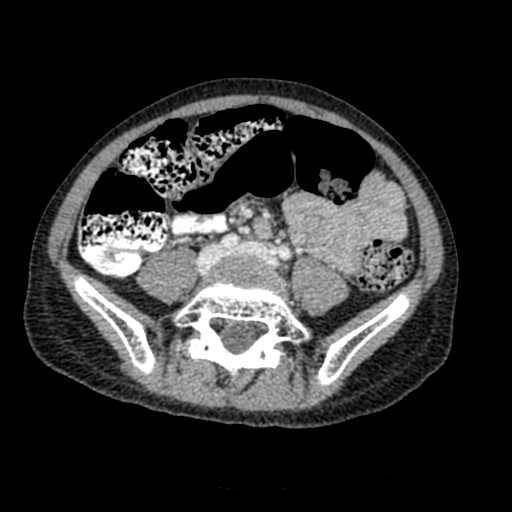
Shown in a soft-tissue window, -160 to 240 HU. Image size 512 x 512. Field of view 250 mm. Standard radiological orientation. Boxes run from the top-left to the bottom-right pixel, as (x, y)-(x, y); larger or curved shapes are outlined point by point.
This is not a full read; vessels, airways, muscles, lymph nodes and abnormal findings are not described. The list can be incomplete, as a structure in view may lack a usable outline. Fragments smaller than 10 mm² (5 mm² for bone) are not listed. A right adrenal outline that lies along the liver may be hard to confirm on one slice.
Transverse CT slice, female, 7 years old, with intravenous and oral contrast.
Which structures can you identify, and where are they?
| Structure | Location |
|---|---|
| Small intestine | outline (375, 169) (390, 178) (403, 192) (407, 230) (399, 241) (378, 238) (367, 243) (361, 251) (360, 268) (355, 275) (344, 273) (299, 248) (292, 239) (287, 219) (277, 213) (252, 219) (220, 233) (173, 235) (170, 232) (175, 216) (218, 216) (242, 200) (277, 199) (293, 188) (327, 204) (344, 206) (356, 198); about 22.9 cm² on this slice |
| Large intestine | outline (246, 103) (293, 110) (347, 127) (365, 137) (373, 146) (375, 162) (357, 194) (344, 203) (334, 204) (292, 184) (273, 197) (242, 195) (218, 213) (176, 210) (169, 217) (165, 243) (158, 249) (145, 251) (140, 266) (129, 275) (107, 276) (90, 267) (78, 248) (78, 218) (92, 186) (112, 158) (162, 120); (360, 240)-(415, 291); about 71.4 cm² on this slice |
| Skeleton | outline (81, 277) (104, 298) (141, 325) (145, 334) (145, 340) (154, 358) (152, 367) (147, 373) (134, 364) (123, 340) (112, 325) (78, 293) (75, 283); outline (219, 283) (243, 290) (261, 290) (279, 297) (308, 333) (308, 339) (285, 339) (275, 343) (272, 348) (280, 354) (274, 367) (239, 367) (233, 373) (213, 360) (193, 358) (188, 350) (190, 340) (198, 340) (201, 334) (191, 324) (176, 323) (175, 318) (202, 290) with a hole (214, 316) (232, 321) (263, 321) (269, 331) (244, 353) (233, 355) (225, 352) (218, 336) (208, 325) (208, 320); outline (401, 294) (407, 300) (407, 307) (404, 312) (382, 327) (359, 347) (335, 379) (326, 384) (322, 383) (319, 378) (319, 371) (325, 361) (330, 346) (382, 312) |
| Outer skin contour | outline (229, 77) (299, 82) (344, 100) (403, 146) (425, 173) (443, 205) (458, 259) (457, 304) (451, 347) (432, 375) (385, 409) (333, 425) (304, 429) (253, 427) (171, 415) (112, 399) (62, 375) (36, 355) (26, 337) (22, 311) (34, 234) (50, 198) (69, 171) (104, 134) (142, 108) (188, 86) |